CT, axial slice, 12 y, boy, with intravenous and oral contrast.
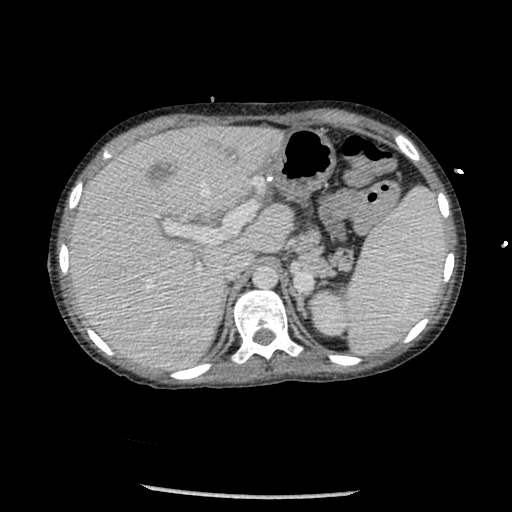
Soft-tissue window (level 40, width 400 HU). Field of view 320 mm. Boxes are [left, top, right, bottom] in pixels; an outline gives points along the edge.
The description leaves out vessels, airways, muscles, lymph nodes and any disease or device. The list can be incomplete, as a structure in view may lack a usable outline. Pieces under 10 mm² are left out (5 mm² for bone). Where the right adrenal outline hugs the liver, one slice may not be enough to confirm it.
On this slice:
Vertebral canal at [252, 327, 276, 345]. Liver: outline 188,127 280,130 281,139 273,159 252,174 251,189 244,200 218,216 161,217 159,227 165,236 215,248 242,233 264,208 279,202 292,210 293,220 280,249 244,250 227,260 223,306 209,347 195,364 179,370 164,370 124,357 88,320 72,285 71,245 80,196 88,182 125,149 158,134; area 135.2 cm². The spleen is at outline 414,186 422,186 433,194 441,214 444,266 437,292 425,314 408,332 381,349 356,353 347,342 348,313 342,296 366,237; area 44.6 cm². Stomach: outline 297,126 314,128 323,133 331,143 336,157 335,165 328,179 305,202 283,195 273,180 274,168 286,132 291,127; area 13.8 cm². Pancreas at outline 310,224 316,226 321,232 321,243 326,247 326,251 323,254 324,256 331,255 341,245 349,246 353,250 354,256 349,271 338,271 327,277 319,277 310,273 300,264 295,254 295,242 298,235; area 7.5 cm². Small bowel at outline 317,207 328,212 344,225 346,230 346,236 343,241 334,242 332,240 318,212; area 2.1 cm². Large bowel at outline 350,132 356,132 382,144 398,159 393,180 400,188 399,197 362,235 353,230 348,219 330,210 322,201 322,196 347,184 343,174 349,163 341,151 341,142; area 19.0 cm². The left adrenal is at [289, 286, 306, 318]. Left kidney at [311, 291, 345, 336]; area 4.9 cm². Bone at [59, 245, 68, 272]; [69, 184, 81, 207]; [88, 330, 111, 354]; [104, 153, 108, 157]; outline 203,364 208,364 209,367 204,372 195,377 187,379 178,379 172,375 178,371 189,369; outline 262,291 272,292 281,301 285,312 287,335 301,350 296,355 292,355 283,349 277,348 268,358 255,352 245,361 239,363 234,360 233,356 239,352 243,340 236,325 234,308 242,296 251,292 with a hole 260,327 266,327 276,335 266,346 260,345 251,339 254,332; [330, 355, 359, 365]; outline 398,136 403,137 412,145 418,155 417,159 411,158 400,148 396,141 396,138; [404, 319, 427, 341]; [438, 193, 448, 216]; [443, 254, 453, 280]. Body surface (skin) at outline 300,100 354,102 388,114 424,144 449,176 463,217 466,254 457,300 437,337 411,359 380,373 341,381 286,381 251,387 161,389 136,383 93,359 80,346 62,318 48,276 48,246 56,206 70,176 87,152 119,123 156,108 207,101.